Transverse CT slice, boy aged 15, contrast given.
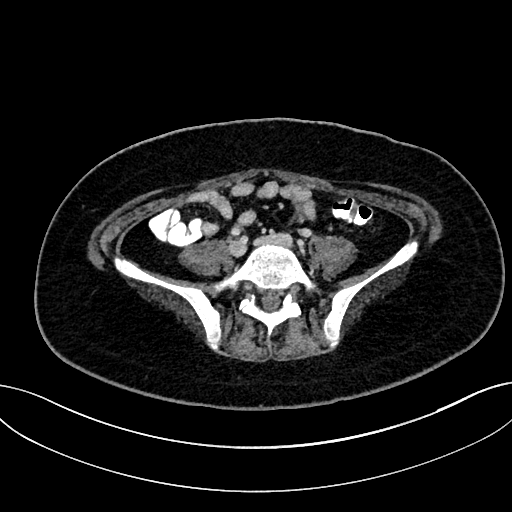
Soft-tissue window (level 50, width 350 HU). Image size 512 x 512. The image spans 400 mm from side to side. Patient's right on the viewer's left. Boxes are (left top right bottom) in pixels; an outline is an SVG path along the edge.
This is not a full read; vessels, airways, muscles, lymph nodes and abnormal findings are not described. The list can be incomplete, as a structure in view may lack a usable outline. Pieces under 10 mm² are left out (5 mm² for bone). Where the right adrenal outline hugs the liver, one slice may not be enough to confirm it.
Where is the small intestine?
Outline M199 191H217L221 193L231 207L232 218L229 220L223 218L207 202H186L177 208L180 215L179 218L186 226L194 217H198L217 225L219 228L217 232L214 235L203 236L185 245H175L156 237L150 229L148 221L190 194Z; (231 182 254 196); (238 210 255 226); outline M268 181H276L281 187L291 184H298L309 189L314 200L315 220L311 221L305 219L301 223L288 224L287 222L289 217L295 211L294 205L289 199L283 197L279 193H276L272 197H259L256 195L258 187Z; 25.5 cm².
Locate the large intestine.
At (330 196 373 225); 5.2 cm².
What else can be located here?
- Bones: outline M116 259L128 262L150 276L168 284L200 290L218 314L219 336L217 340H209L201 319L193 306L182 295L162 285L127 275L116 266Z; outline M266 245L280 246L289 250L295 256L309 280L310 286L300 281H294L282 288L260 287L250 279H238L233 284L221 285L242 267L256 249Z; outline M288 294L291 296V301L297 304L300 312L296 316L288 317L276 324L269 333L268 327L265 323L244 312L240 308V304L243 300L246 299L251 301L253 296V304L259 311H262L267 314L279 312L284 306L283 301Z; outline M409 245L410 246L407 253V259L405 261L377 275L364 284L353 295L341 319L337 338L334 340L330 339L326 334L324 325L327 317L332 310V300L334 296L339 291L367 279L381 269L402 248Z
- Skin surface: outline M253 118L318 120L376 132L434 152L467 179L491 215L504 267L499 308L491 325L475 345L430 373L387 391L319 407L273 411H228L153 399L86 375L67 365L52 351L36 320V269L50 222L77 182L106 158L143 140L181 128Z